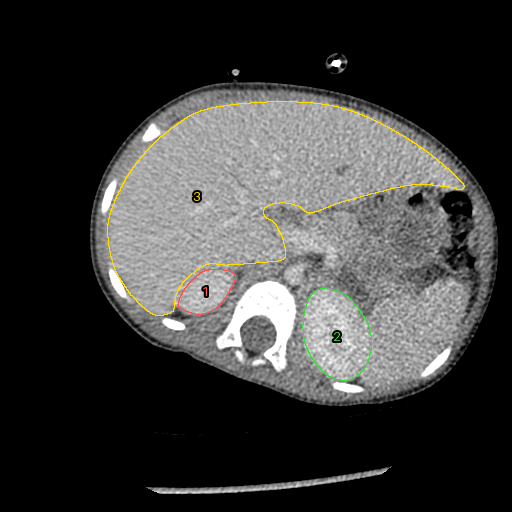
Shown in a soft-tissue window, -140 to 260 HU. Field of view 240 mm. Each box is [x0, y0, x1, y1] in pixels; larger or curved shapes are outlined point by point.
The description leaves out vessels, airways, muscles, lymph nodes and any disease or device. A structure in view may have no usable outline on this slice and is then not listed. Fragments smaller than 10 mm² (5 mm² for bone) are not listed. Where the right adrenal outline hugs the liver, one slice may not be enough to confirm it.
CT, axial slice, female aged 2, IV and oral contrast given.
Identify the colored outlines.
1: right kidney
2: left kidney
3: liver
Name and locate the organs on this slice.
Liver at outline 266,101 328,104 367,116 426,150 464,187 405,185 309,213 290,203 268,205 263,213 276,224 282,236 285,247 283,259 206,264 179,287 173,311 163,315 150,313 130,295 110,256 107,224 122,183 145,151 187,116 216,106; about 85.6 cm² on this slice. Right kidney: [177, 269, 235, 314]; about 4.1 cm² on this slice. Spinal canal: [241, 316, 275, 351]. Gallbladder at [267, 206, 299, 220]. Left kidney at outline 320,288 334,289 348,296 369,326 371,350 368,361 357,376 348,380 335,379 325,374 310,356 304,342 304,309 310,295; about 10.9 cm² on this slice. The spleen is at outline 444,277 460,278 469,289 465,312 453,334 425,364 408,376 382,385 364,384 362,381 370,366 380,311 392,301; about 15.1 cm² on this slice. The skeleton is at [101, 181, 116, 211]; [109, 269, 126, 297]; [143, 124, 160, 141]; [163, 318, 184, 330]; outline 265,281 275,281 284,286 293,296 295,304 295,317 285,346 285,365 280,370 276,369 264,355 275,343 277,333 275,325 263,314 253,315 243,322 239,328 241,339 239,346 220,348 216,342 226,330 237,303 244,293 254,284; [236, 352, 241, 359]; [253, 359, 263, 364]; [333, 381, 361, 392]; [422, 349, 449, 376]. Outer skin contour at outline 246,79 326,88 391,110 443,143 466,166 483,191 497,227 498,253 493,289 465,351 455,365 430,387 394,401 349,407 294,399 154,345 121,318 103,293 91,259 90,219 98,185 118,148 144,119 174,98 219,81 239,83.